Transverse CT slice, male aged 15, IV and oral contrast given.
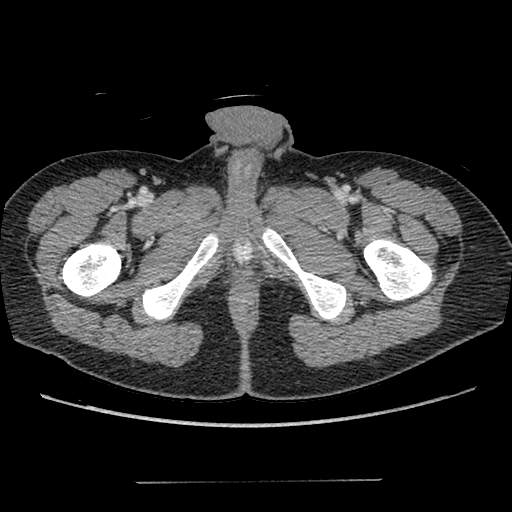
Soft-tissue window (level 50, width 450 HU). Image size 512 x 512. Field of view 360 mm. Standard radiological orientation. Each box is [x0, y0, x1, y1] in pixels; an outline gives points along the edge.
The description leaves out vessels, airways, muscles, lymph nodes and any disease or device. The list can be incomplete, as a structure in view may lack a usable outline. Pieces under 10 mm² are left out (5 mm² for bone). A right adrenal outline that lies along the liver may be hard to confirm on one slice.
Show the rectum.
Outline 242,301 252,302 255,308 255,316 253,320 248,323 240,321 236,315 236,306 238,303.
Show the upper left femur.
Outline 380,240 406,248 426,265 431,276 424,288 402,300 391,299 384,293 377,275 364,256 366,246.
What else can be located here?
- Upper right femur: outline 92,245 102,245 112,248 121,261 121,271 110,283 96,293 80,295 73,292 64,282 63,267 74,253
- Remaining bones: outline 210,234 214,235 217,239 216,250 192,277 172,312 167,317 161,319 148,315 144,310 142,299 146,290 165,285 177,277 198,250 203,240; outline 267,229 279,235 290,249 303,271 339,284 345,289 346,299 344,306 334,318 327,319 319,314 314,308 298,275 266,246 262,236
- Body surface (skin): outline 233,104 253,104 279,114 288,123 295,144 309,154 324,156 354,150 387,152 429,164 460,181 488,208 510,236 510,295 500,322 490,331 388,381 344,395 283,403 251,397 204,403 143,395 104,383 56,357 22,344 12,331 1,295 1,216 14,192 44,167 77,154 136,150 169,158 186,156 208,139 209,115 222,106